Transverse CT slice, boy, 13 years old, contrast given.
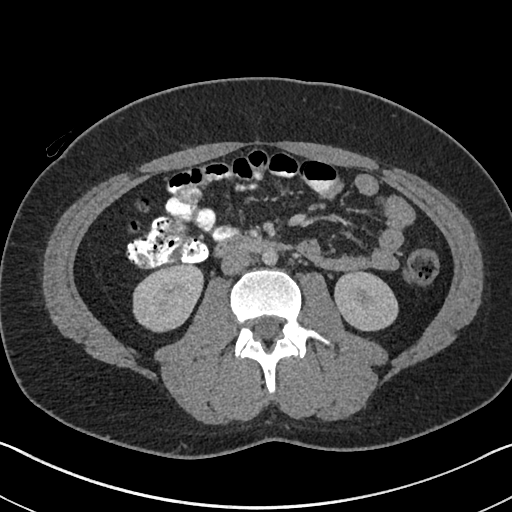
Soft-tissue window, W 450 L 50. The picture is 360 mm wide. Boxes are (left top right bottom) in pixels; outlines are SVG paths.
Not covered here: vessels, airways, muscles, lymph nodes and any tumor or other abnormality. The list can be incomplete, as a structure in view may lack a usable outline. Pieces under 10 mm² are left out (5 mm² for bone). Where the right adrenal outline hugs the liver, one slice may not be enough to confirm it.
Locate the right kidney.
Outline M182 263L197 266L204 277L201 293L191 312L182 325L170 331L155 332L143 327L132 312V294L135 287L152 272Z.
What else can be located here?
Spinal canal: outline M264 319L274 320L278 324L277 332L271 338L262 337L256 330V325L258 322Z
Duodenum: outline M237 235H246L256 239H264L279 243L290 244L293 246V248L281 251L268 249L265 251L257 252H229L221 257H217L214 253V247L219 242Z
Small intestine: outline M254 148L269 154L285 152L300 160L315 159L329 163L342 175L341 190L332 201L323 200L298 176L282 178L268 172L258 187L241 192L236 191L231 182L212 181L203 188L199 202L213 209L219 223L241 230L219 241L185 220L166 213L168 198L163 187L166 177L201 164L227 163Z; outline M361 173L370 174L377 179L379 191L383 196L401 195L414 210L415 220L405 232L403 242L393 253L401 264L398 270L356 268L347 271H331L316 265L297 250L299 244L309 238L317 239L320 253L325 258L368 254L376 247L385 218L378 208V200L361 193L356 187L355 178Z
Large intestine: outline M162 215L185 222L190 235L206 244L208 256L204 261L174 262L149 270L137 269L129 262L125 248L128 241L134 236L127 232L128 219L132 218L141 222L142 230L135 234L140 236L149 230L154 218Z; outline M140 195H145L151 200L152 209L150 212L144 214L139 212L135 208V200Z; outline M421 247H427L434 250L439 256L441 263V268L438 276L428 287H417L411 285L407 283L402 277V267L408 254L412 250Z
Left kidney: outline M351 271L371 273L380 278L393 292L398 304V314L394 322L388 327L375 332H365L350 325L340 314L334 299V288L338 279Z
Bones: outline M263 270L282 272L295 283L301 302L296 317L297 324L305 330H312L327 341L326 343L309 335L305 339L303 357L298 354L280 358L275 364V387L271 392L266 385L260 363L253 358L235 354L236 342L241 330L246 328L252 333L253 340L260 343L264 352L270 354L277 341L284 337L282 330L288 320L264 313L241 322L232 310L230 297L234 286L245 274Z
Skin surface: outline M250 76L340 84L395 102L450 135L491 177L511 209V381L484 406L440 429L377 449L329 451L268 441L213 457L174 459L133 451L86 435L47 414L24 394L1 348L0 259L16 212L34 181L77 134L135 100L185 84Z